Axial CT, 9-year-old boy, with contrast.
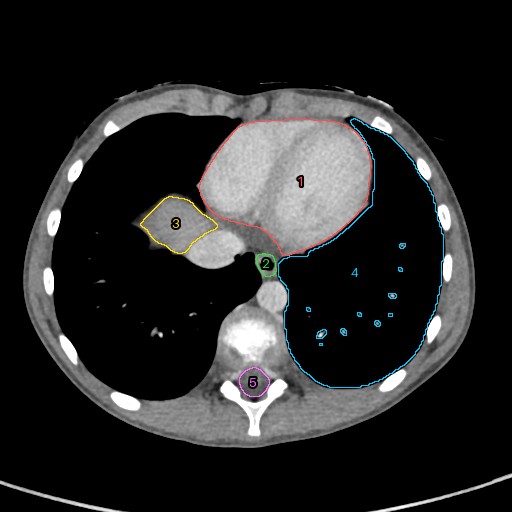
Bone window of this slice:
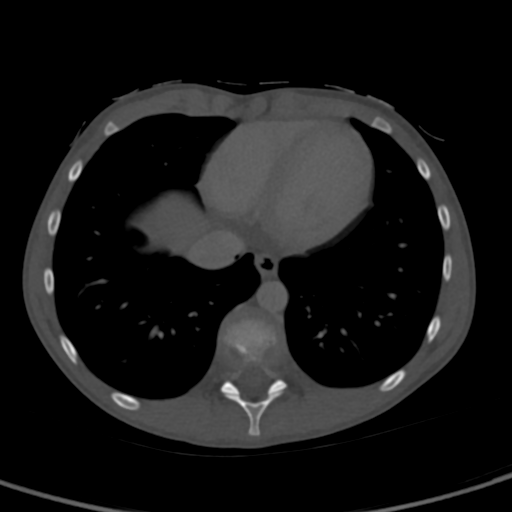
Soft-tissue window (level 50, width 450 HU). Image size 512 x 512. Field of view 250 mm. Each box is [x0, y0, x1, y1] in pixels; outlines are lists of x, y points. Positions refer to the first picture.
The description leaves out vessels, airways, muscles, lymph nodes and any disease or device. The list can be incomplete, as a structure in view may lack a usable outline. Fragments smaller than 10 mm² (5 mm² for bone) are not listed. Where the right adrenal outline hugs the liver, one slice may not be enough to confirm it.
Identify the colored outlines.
1: heart
2: esophagus
3: liver
4: left lung
5: spinal canal
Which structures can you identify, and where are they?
Spinal canal: outline 252,367 260,369 269,379 269,384 266,390 259,396 249,396 245,394 239,384 240,375 245,370
Right lung: outline 157,114 224,116 234,120 236,125 205,158 194,185 196,198 185,191 165,191 127,221 147,239 141,250 165,251 204,270 225,268 238,257 250,253 260,282 248,299 231,308 221,320 213,358 205,374 181,395 147,399 105,383 81,359 56,314 52,253 62,209 88,161 107,138 141,118 with a hole 155,325 164,333 162,338 149,336
Left lung: outline 353,118 390,136 413,161 427,183 443,234 441,285 423,340 404,365 368,385 329,387 304,372 290,353 284,328 288,290 278,276 278,263 289,256 306,256 310,250 329,242 372,204 374,160 366,142 351,124
Heart: outline 284,119 327,120 345,124 364,141 370,160 367,199 358,213 332,236 289,255 282,255 277,244 261,228 230,221 213,213 199,191 204,172 237,127 248,122
Esophagus: [255, 253, 276, 276]
Liver: outline 168,196 189,200 217,224 215,229 198,238 182,253 174,252 165,245 158,243 140,225 143,219
Bones: [43, 268, 53, 294]; [47, 210, 60, 235]; [60, 335, 76, 363]; [67, 160, 82, 181]; [104, 121, 118, 135]; [111, 392, 139, 410]; outline 277,379 281,379 286,384 286,386 281,394 274,398 261,414 258,424 259,435 250,435 248,433 250,426 250,420 248,415 237,402 226,397 220,390 220,388 224,382 229,381 237,388 239,391 239,395 243,400 256,403 267,397 268,388; outline 242,320 262,322 266,327 271,328 274,333 276,340 275,343 273,344 270,341 269,345 258,356 258,360 250,359 247,361 245,359 245,355 240,353 235,347 228,344 224,340 228,329 233,325 240,323; [371, 117, 391, 132]; [379, 370, 405, 391]; [417, 158, 431, 179]; [427, 316, 441, 342]; [438, 205, 450, 229]; [443, 255, 452, 280]
Skin surface: outline 168,82 198,84 240,94 274,88 348,90 384,102 418,133 439,163 459,204 474,267 475,292 469,326 457,350 440,369 397,403 369,419 319,437 262,447 215,447 157,435 112,415 77,387 50,355 28,314 23,272 30,233 48,189 79,135 119,98